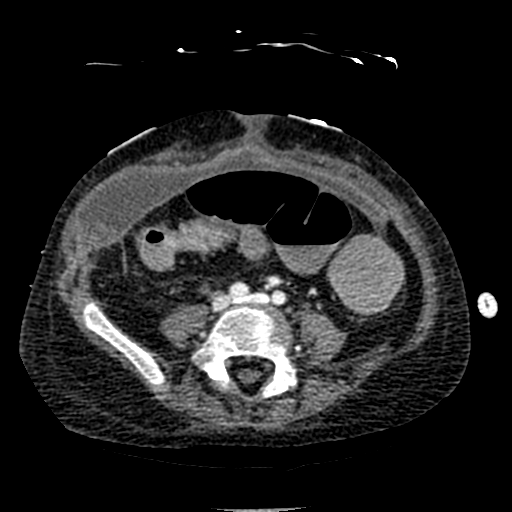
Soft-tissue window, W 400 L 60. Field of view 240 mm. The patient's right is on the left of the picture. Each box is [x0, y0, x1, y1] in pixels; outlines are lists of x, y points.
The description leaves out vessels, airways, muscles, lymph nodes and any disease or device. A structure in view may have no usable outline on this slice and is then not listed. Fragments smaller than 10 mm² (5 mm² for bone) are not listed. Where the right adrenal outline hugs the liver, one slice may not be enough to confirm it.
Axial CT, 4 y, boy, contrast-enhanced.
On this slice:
The large bowel is at outline 189,220 201,220 232,228 255,228 266,237 270,251 263,259 250,261 243,256 239,244 233,242 219,251 208,254 181,250 176,253 172,267 166,270 154,271 147,268 138,253 137,233 150,224 159,223 176,229; outline 359,234 372,234 381,238 398,253 404,267 403,281 394,301 386,309 374,313 360,313 347,307 328,279 328,271 339,251; area 19.4 cm². The small bowel is at outline 244,168 280,170 303,176 337,195 348,206 353,218 352,229 321,271 304,275 289,270 279,259 270,236 261,227 207,219 192,209 185,196 189,185 212,174; area 23.3 cm². The bone is at outline 91,303 116,330 151,357 163,377 163,380 160,383 153,383 123,351 87,326 84,309; outline 239,308 261,310 270,319 268,340 271,344 284,349 284,355 294,370 295,383 284,391 274,395 264,395 266,387 273,379 276,367 268,357 243,353 228,356 223,361 228,376 226,383 211,378 192,359 208,340 222,316 230,310. The body surface (skin) is at outline 207,110 294,115 330,124 382,157 421,198 443,230 457,261 467,288 465,295 471,329 465,370 454,389 439,403 415,419 390,429 295,447 135,447 84,436 69,428 56,415 30,375 19,342 28,295 54,218 77,181 113,148 140,132.